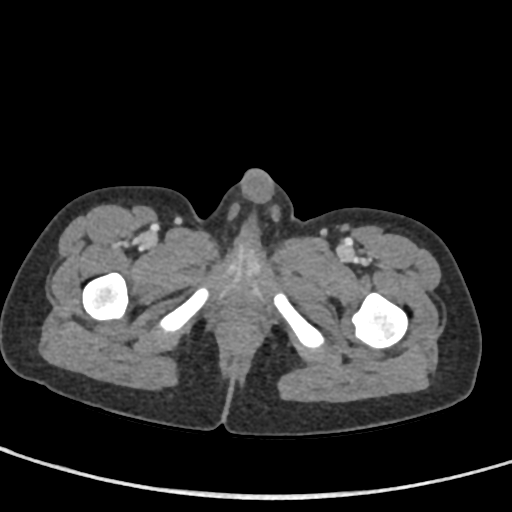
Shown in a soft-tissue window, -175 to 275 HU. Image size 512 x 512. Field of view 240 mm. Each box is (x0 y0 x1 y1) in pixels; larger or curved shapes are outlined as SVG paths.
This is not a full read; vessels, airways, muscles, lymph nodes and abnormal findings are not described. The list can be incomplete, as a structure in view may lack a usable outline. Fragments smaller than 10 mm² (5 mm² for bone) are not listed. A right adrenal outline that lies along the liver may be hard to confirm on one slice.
Axial CT, 4 y, boy, with contrast.
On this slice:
- Rectum: (226 316 250 354)
- Right proximal femur: (82 273 128 319)
- Left proximal femur: (352 293 407 347)
- Other bones: outline M201 288H204L208 294L203 304L179 328L173 331L165 330L160 324L164 317L182 305Z; outline M280 293L284 295L290 305L311 326L319 332L323 338V341L318 346L308 347L299 340L287 320L274 303L275 296Z
- Skin surface: outline M253 171L269 176L303 215L314 216L356 207L384 210L423 224L441 239L467 286L481 333V356L475 382L461 401L432 417L376 431L306 439H255L224 431H176L114 417L66 401L1 363V299L38 236L68 203L101 188L155 186L172 190L196 208L207 210L238 180Z